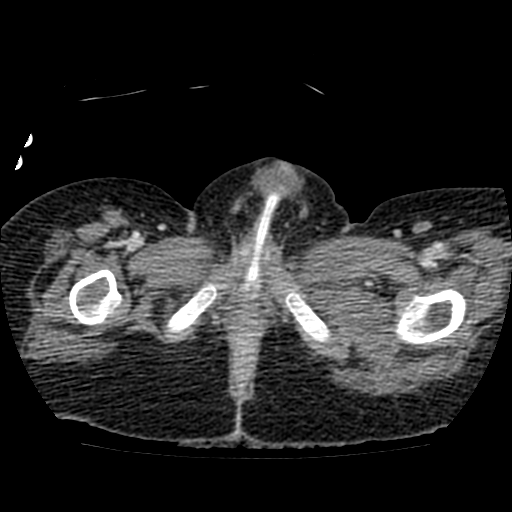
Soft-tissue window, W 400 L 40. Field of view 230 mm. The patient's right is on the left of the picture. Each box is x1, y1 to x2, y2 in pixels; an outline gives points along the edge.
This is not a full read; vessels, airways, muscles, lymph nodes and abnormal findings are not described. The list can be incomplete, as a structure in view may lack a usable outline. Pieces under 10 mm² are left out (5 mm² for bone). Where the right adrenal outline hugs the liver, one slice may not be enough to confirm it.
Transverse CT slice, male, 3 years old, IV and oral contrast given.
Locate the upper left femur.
Outline [448, 289, 455, 290, 464, 301, 463, 317, 459, 325, 448, 335, 433, 341, 419, 344, 410, 344, 403, 341, 399, 337, 396, 328, 409, 301, 414, 296, 427, 297]; area 5.6 cm².
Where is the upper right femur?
At x1=68 y1=269 x2=122 y2=323; area 4.3 cm².
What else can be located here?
Remaining bones: outline [210, 285, 215, 288, 215, 296, 210, 303, 199, 313, 189, 325, 179, 330, 173, 330, 169, 325, 172, 317, 192, 298, 196, 296, 203, 288, 206, 288]; outline [292, 293, 297, 294, 299, 298, 324, 324, 327, 330, 327, 336, 323, 340, 316, 339, 306, 331, 290, 309, 286, 302, 286, 299, 288, 295]
Body surface (skin): outline [264, 158, 286, 160, 313, 172, 329, 186, 341, 204, 357, 216, 397, 196, 436, 188, 484, 187, 503, 198, 510, 209, 510, 303, 485, 367, 457, 412, 438, 429, 418, 437, 310, 450, 190, 449, 118, 435, 57, 413, 29, 373, 1, 302, 1, 224, 38, 196, 72, 182, 91, 178, 130, 178, 152, 184, 180, 200, 189, 200, 228, 170]